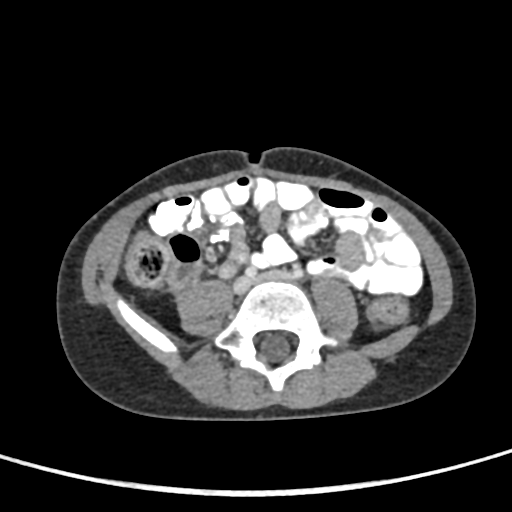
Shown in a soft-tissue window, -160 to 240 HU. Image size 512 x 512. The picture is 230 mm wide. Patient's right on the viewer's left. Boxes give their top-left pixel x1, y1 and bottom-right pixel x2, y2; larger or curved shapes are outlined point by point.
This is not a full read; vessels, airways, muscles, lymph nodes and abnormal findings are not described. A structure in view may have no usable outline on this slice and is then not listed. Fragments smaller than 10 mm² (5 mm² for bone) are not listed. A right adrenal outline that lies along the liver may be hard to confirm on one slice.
Pediatric CT, axial slice, 4 y, female, contrast given.
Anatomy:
[{"structure": "large bowel", "location": ["x1=124 y1=230 x2=171 y2=288", "x1=364 y1=292 x2=410 y2=331"], "area": "area 7.4 cm²"},
{"structure": "small bowel", "location": ["outline [248, 173, 344, 188, 382, 206, 406, 231, 420, 252, 425, 272, 420, 291, 411, 295, 392, 289, 372, 294, 337, 277, 310, 275, 305, 263, 334, 245, 337, 235, 334, 227, 310, 236, 307, 244, 298, 251, 299, 258, 291, 263, 265, 269, 249, 264, 229, 278, 220, 277, 218, 268, 230, 245, 226, 242, 212, 243, 203, 250, 205, 269, 200, 279, 181, 290, 172, 291, 167, 281, 173, 256, 164, 238, 148, 227, 148, 214, 171, 195, 206, 188]"], "area": "area 43.8 cm²"},
{"structure": "bone", "location": ["outline [119, 300, 121, 300, 144, 321, 163, 334, 173, 344, 175, 350, 164, 351, 147, 340, 133, 328, 123, 317, 118, 307]", "outline [267, 282, 294, 284, 305, 294, 320, 333, 335, 341, 334, 344, 322, 344, 317, 351, 319, 362, 310, 368, 291, 373, 283, 381, 280, 390, 272, 387, 265, 374, 243, 367, 241, 361, 228, 349, 216, 343, 216, 338, 234, 320, 250, 291] with a hole [263, 329, 295, 332, 300, 339, 295, 359, 273, 371, 268, 371, 257, 361, 252, 336]"]},
{"structure": "body surface (skin)", "location": ["outline [283, 147, 320, 152, 370, 174, 430, 213, 455, 239, 468, 263, 475, 291, 473, 333, 457, 367, 437, 387, 412, 401, 384, 409, 327, 417, 263, 421, 167, 419, 133, 413, 97, 395, 73, 369, 58, 330, 58, 275, 73, 237, 113, 198, 164, 166, 210, 151, 259, 153]"]}]